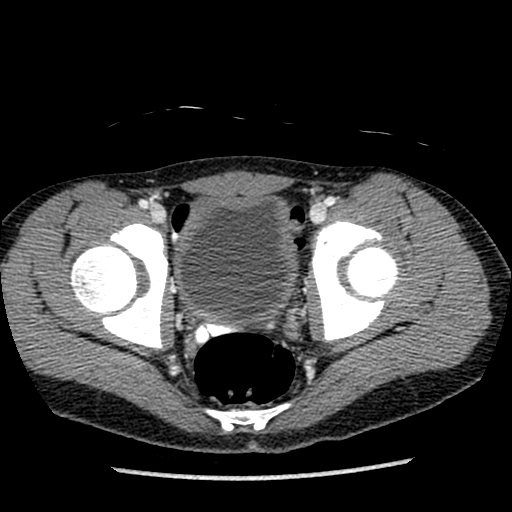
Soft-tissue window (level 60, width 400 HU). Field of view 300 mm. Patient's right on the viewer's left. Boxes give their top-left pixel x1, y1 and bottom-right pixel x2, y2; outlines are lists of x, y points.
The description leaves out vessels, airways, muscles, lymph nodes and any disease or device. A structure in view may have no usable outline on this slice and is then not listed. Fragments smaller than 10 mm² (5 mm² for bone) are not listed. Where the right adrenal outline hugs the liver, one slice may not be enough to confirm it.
Transverse CT slice, 14 y, male.
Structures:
- Small intestine: x1=169 y1=201 x2=188 y2=238; outline [199, 324, 211, 325, 224, 329, 211, 333, 201, 340, 197, 341, 195, 339, 195, 330]
- Large intestine: x1=292 y1=201 x2=308 y2=253
- Urinary bladder: outline [268, 195, 283, 198, 290, 209, 297, 250, 297, 276, 288, 304, 276, 319, 249, 326, 225, 326, 197, 318, 182, 300, 174, 277, 175, 244, 188, 218, 190, 205, 205, 196, 226, 199]
- Rectum: outline [242, 331, 273, 336, 294, 354, 298, 364, 295, 383, 278, 401, 258, 407, 230, 408, 207, 401, 195, 390, 191, 362, 198, 347, 216, 334]
- Right femoral head: outline [98, 246, 108, 246, 123, 252, 131, 262, 135, 280, 134, 292, 130, 299, 122, 306, 104, 312, 90, 309, 81, 302, 74, 291, 71, 277, 72, 267, 77, 258]
- Left femoral head: x1=350 y1=250 x2=395 y2=295
- Other bones: outline [135, 223, 147, 226, 160, 234, 163, 242, 162, 252, 167, 261, 159, 320, 161, 347, 158, 348, 121, 338, 106, 329, 102, 323, 103, 318, 115, 316, 130, 308, 138, 298, 145, 296, 150, 288, 149, 274, 143, 261, 110, 239, 113, 233, 118, 233, 126, 226]; outline [283, 404, 289, 405, 285, 409, 273, 415, 261, 429, 255, 429, 252, 423, 243, 424, 231, 422, 230, 423, 233, 426, 233, 428, 228, 431, 222, 427, 222, 424, 219, 419, 207, 412, 207, 410, 216, 410, 219, 412, 269, 410]; outline [337, 221, 347, 221, 370, 228, 380, 235, 379, 239, 374, 237, 364, 240, 342, 256, 337, 261, 336, 277, 350, 296, 372, 303, 384, 303, 379, 314, 367, 327, 351, 335, 328, 340, 324, 336, 321, 302, 312, 259, 319, 233]
- Skin surface: outline [234, 155, 270, 156, 334, 166, 390, 168, 436, 186, 459, 201, 483, 226, 511, 269, 510, 298, 497, 339, 478, 379, 460, 393, 416, 415, 348, 439, 277, 455, 208, 455, 175, 451, 113, 435, 55, 412, 23, 362, 1, 299, 1, 220, 34, 192, 65, 180, 95, 174, 139, 172, 187, 160]